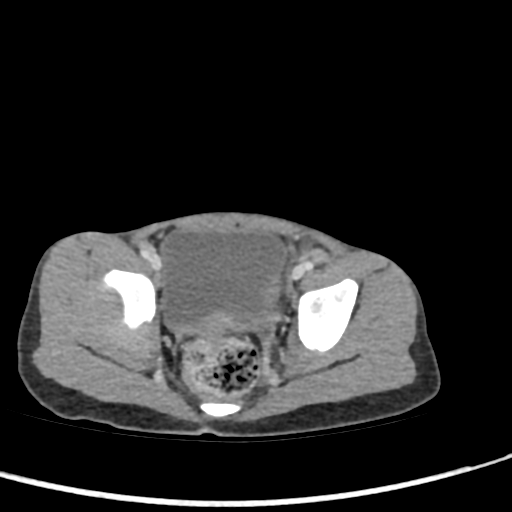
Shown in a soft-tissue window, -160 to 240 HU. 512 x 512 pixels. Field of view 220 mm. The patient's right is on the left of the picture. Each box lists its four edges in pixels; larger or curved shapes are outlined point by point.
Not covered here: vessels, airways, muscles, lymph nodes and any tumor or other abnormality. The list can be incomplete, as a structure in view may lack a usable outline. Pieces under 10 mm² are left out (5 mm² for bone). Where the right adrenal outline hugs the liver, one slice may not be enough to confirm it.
Axial CT image, 3 y, female, contrast given.
Outlined structures:
| Label | Position |
|---|---|
| Urinary bladder | outline (181, 229) (254, 230) (271, 234) (282, 242) (285, 258) (271, 286) (267, 307) (259, 316) (220, 316) (188, 330) (177, 330) (167, 325) (163, 309) (161, 244) (170, 232); 19.2 cm² |
| Rectum | outline (212, 336) (237, 338) (252, 344) (257, 350) (260, 359) (259, 375) (253, 386) (242, 395) (230, 399) (207, 399) (194, 393) (184, 382) (182, 361) (186, 346) (194, 340); 7.8 cm² |
| Uterus and cervix | left=200, top=318, right=241, bottom=334 |
| Bones | outline (115, 269) (141, 274) (151, 282) (154, 290) (155, 310) (149, 321) (145, 320) (134, 328) (131, 328) (125, 323) (122, 296) (115, 288) (108, 286) (104, 281) (105, 276); left=201, top=403, right=239, bottom=416; outline (345, 279) (353, 280) (356, 283) (357, 292) (348, 322) (341, 336) (330, 348) (324, 351) (306, 347) (298, 332) (300, 298) (307, 292) (332, 286) |
| Skin surface | outline (210, 211) (253, 212) (293, 220) (376, 252) (399, 266) (421, 299) (437, 361) (439, 380) (431, 398) (410, 411) (385, 419) (281, 438) (147, 435) (67, 419) (43, 407) (26, 388) (20, 375) (17, 338) (30, 285) (45, 252) (57, 241) (76, 233) (127, 230) |